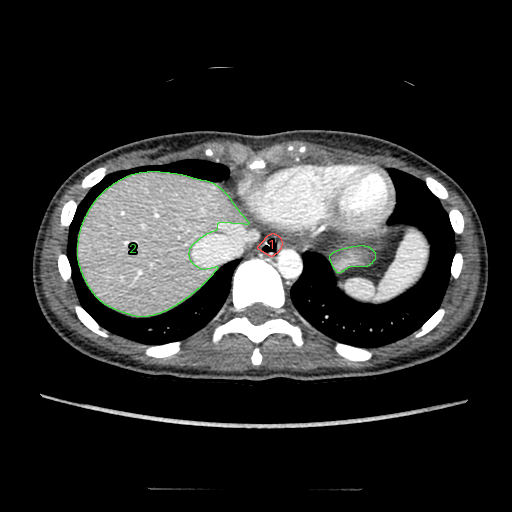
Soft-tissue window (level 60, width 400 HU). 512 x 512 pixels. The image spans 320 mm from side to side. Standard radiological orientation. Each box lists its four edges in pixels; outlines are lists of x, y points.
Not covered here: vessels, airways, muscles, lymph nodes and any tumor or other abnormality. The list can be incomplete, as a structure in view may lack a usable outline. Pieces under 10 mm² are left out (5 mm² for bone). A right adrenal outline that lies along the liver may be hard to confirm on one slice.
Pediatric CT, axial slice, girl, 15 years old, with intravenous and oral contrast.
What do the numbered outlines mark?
1: esophagus
2: liver
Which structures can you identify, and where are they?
Vertebral canal at outline (253, 303) (262, 303) (271, 309) (270, 316) (261, 324) (252, 323) (245, 315) (246, 308). Right lung: outline (186, 157) (221, 162) (229, 168) (229, 177) (213, 183) (174, 173) (146, 171) (119, 180) (95, 200) (82, 222) (77, 243) (79, 266) (85, 281) (101, 301) (133, 316) (149, 316) (171, 308) (194, 292) (221, 265) (236, 260) (230, 294) (215, 319) (187, 339) (160, 345) (127, 341) (102, 328) (77, 301) (65, 252) (67, 230) (80, 200) (107, 174). Left lung at outline (391, 169) (420, 180) (439, 201) (453, 231) (453, 256) (437, 308) (410, 333) (387, 343) (366, 345) (350, 338) (332, 336) (311, 323) (294, 304) (292, 287) (302, 275) (307, 253) (323, 257) (329, 265) (333, 287) (358, 304) (387, 304) (419, 283) (430, 263) (432, 244) (419, 226) (393, 219) (398, 202). Heart: outline (305, 164) (374, 164) (380, 167) (395, 189) (391, 211) (378, 229) (368, 236) (335, 230) (324, 224) (307, 233) (295, 234) (259, 223) (240, 201) (238, 184) (251, 175). The esophagus is at outline (271, 233) (278, 235) (282, 241) (281, 248) (277, 253) (272, 256) (264, 253) (257, 248) (257, 246) (264, 238). The right breast is at outline (156, 137) (175, 137) (188, 140) (192, 143) (190, 146) (184, 149) (171, 153) (153, 156) (135, 155) (93, 169) (90, 167) (93, 162) (102, 154) (126, 144). Liver at outline (147, 171) (182, 174) (214, 183) (229, 196) (249, 223) (219, 222) (217, 229) (201, 237) (188, 253) (190, 260) (200, 268) (217, 266) (213, 274) (169, 309) (153, 315) (136, 316) (116, 310) (94, 295) (78, 264) (77, 243) (84, 217) (96, 198) (118, 180); outline (358, 245) (368, 246) (375, 252) (375, 259) (372, 263) (367, 266) (350, 266) (341, 272) (336, 272) (330, 262) (329, 255) (336, 250). The spleen is at outline (407, 226) (418, 229) (429, 244) (429, 255) (419, 279) (403, 292) (383, 302) (365, 302) (346, 294) (338, 285) (340, 280) (363, 277) (376, 286) (378, 285) (395, 257) (405, 233) (404, 228). Bone: left=58, top=255, right=70, bottom=279; outline (69, 201) (73, 201) (75, 203) (75, 211) (70, 222) (67, 225) (64, 225) (61, 222) (62, 209) (64, 205); outline (78, 307) (82, 308) (93, 319) (99, 330) (103, 332) (105, 335) (100, 335) (94, 332) (80, 320) (76, 312) (76, 308); outline (99, 168) (102, 168) (104, 170) (101, 179) (93, 185) (84, 187) (82, 185) (83, 180) (89, 174); outline (174, 342) (176, 342) (179, 345) (179, 348) (175, 353) (167, 357) (154, 357) (147, 353) (147, 350) (151, 347) (161, 346); outline (234, 318) (245, 318) (250, 323) (257, 326) (270, 320) (284, 320) (299, 329) (302, 342) (300, 345) (297, 345) (292, 337) (287, 333) (271, 333) (260, 341) (253, 341) (242, 333) (231, 331) (223, 334) (217, 340) (215, 340) (214, 333) (216, 329); outline (253, 259) (262, 261) (277, 273) (283, 289) (283, 303) (280, 307) (272, 307) (260, 301) (240, 309) (234, 306) (232, 299) (234, 275) (244, 262); left=250, top=160, right=264, bottom=168; left=252, top=349, right=261, bottom=364; outline (339, 344) (364, 350) (368, 352) (370, 355) (367, 359) (362, 361) (350, 360) (341, 355) (337, 351) (336, 347); outline (439, 310) (443, 311) (441, 319) (429, 331) (419, 336) (418, 334) (424, 324); left=426, top=178, right=447, bottom=197; left=450, top=210, right=463, bottom=232; left=452, top=254, right=462, bottom=277. Body surface (skin): outline (199, 130) (239, 134) (273, 134) (292, 130) (354, 132) (397, 144) (437, 167) (468, 197) (485, 238) (487, 285) (481, 309) (470, 329) (444, 354) (411, 369) (368, 379) (320, 382) (191, 380) (137, 375) (92, 359) (75, 349) (44, 316) (33, 285) (36, 237) (53, 196) (79, 168) (105, 152) (154, 136).